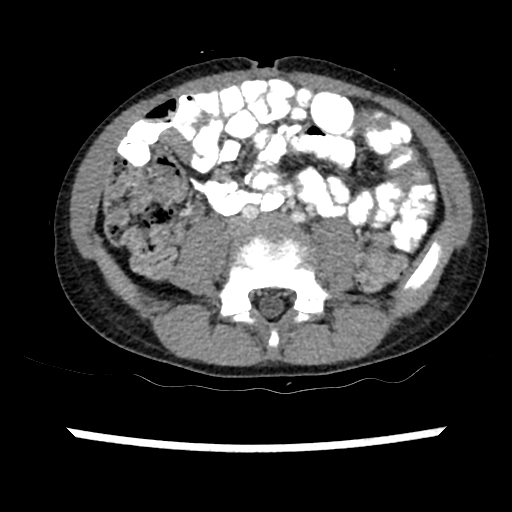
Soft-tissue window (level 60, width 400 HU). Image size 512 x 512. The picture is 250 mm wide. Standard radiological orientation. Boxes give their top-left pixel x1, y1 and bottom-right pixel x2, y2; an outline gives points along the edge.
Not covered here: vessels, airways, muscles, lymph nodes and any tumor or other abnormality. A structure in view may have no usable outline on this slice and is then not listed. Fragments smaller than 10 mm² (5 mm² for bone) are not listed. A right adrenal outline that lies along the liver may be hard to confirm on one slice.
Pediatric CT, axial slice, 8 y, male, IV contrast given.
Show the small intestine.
Outline [269, 77, 282, 78, 305, 88, 338, 93, 354, 104, 367, 103, 394, 114, 410, 129, 411, 140, 429, 167, 437, 192, 434, 218, 417, 253, 410, 254, 397, 248, 391, 230, 356, 226, 344, 215, 321, 218, 314, 204, 307, 202, 303, 205, 296, 196, 290, 197, 273, 213, 263, 215, 258, 204, 248, 203, 237, 214, 223, 217, 191, 182, 186, 197, 177, 202, 153, 178, 145, 164, 134, 165, 117, 150, 125, 132, 162, 100] with a hole [354, 134, 360, 135, 372, 150, 385, 157, 387, 168, 381, 184, 353, 192, 340, 174, 324, 177, 315, 164, 306, 166, 291, 178, 281, 177, 279, 160, 290, 152, 308, 153, 350, 169, 356, 154] with a hole [250, 137, 256, 143, 257, 154, 249, 170, 237, 180, 223, 182, 210, 178, 200, 182, 191, 178, 183, 168, 187, 166, 204, 173, 225, 161, 233, 162]; x1=190 y1=200 x2=206 y2=222.
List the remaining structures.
Large intestine: outline [117, 154, 133, 166, 142, 165, 147, 169, 151, 179, 169, 194, 183, 223, 184, 235, 179, 254, 163, 281, 135, 274, 130, 268, 128, 250, 113, 245, 103, 230, 104, 189]; x1=355 y1=231 x2=409 y2=293
Bones: outline [257, 238, 276, 247, 286, 241, 297, 246, 299, 266, 313, 274, 316, 283, 326, 295, 320, 311, 299, 320, 294, 307, 295, 292, 286, 287, 267, 286, 249, 292, 249, 321, 238, 321, 231, 315, 222, 313, 221, 293, 230, 278, 230, 272, 238, 264, 242, 249]; x1=270 y1=333 x2=277 y2=345; outline [434, 244, 436, 244, 439, 247, 439, 255, 437, 262, 430, 275, 418, 287, 408, 287, 406, 285, 408, 280, 421, 263, 432, 245]
Skin surface: outline [292, 56, 317, 58, 345, 66, 395, 88, 430, 113, 459, 145, 479, 183, 488, 228, 483, 276, 467, 309, 446, 331, 411, 352, 349, 371, 302, 379, 211, 377, 132, 353, 99, 335, 68, 301, 58, 279, 54, 259, 56, 202, 66, 172, 83, 143, 123, 102, 176, 70, 215, 58, 246, 58, 266, 63]